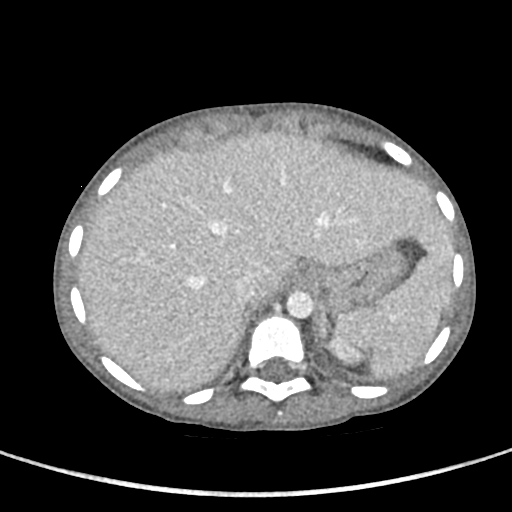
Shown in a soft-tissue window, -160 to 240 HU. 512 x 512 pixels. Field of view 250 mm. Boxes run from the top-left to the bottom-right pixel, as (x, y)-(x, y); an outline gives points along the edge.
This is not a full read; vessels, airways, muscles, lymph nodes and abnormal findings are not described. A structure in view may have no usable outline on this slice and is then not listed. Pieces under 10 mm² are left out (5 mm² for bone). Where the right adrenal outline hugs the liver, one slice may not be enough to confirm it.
CT, axial slice, 5 y, female, contrast given.
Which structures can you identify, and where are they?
- Spinal canal: (264, 358)-(286, 381)
- Esophagus: (293, 272)-(305, 283)
- Liver: outline (252, 132) (307, 138) (421, 183) (431, 193) (441, 212) (449, 230) (449, 246) (440, 253) (433, 253) (413, 235) (407, 234) (395, 238) (376, 253) (341, 266) (296, 256) (281, 289) (271, 296) (260, 296) (256, 282) (247, 275) (240, 275) (233, 281) (232, 289) (242, 308) (242, 331) (226, 367) (214, 378) (193, 387) (171, 391) (153, 389) (139, 382) (104, 351) (90, 324) (78, 279) (80, 256) (90, 229) (107, 199) (148, 160) (178, 148)
- Spleen: outline (451, 245) (449, 298) (425, 352) (406, 374) (391, 378) (375, 377) (366, 354) (337, 335) (336, 324) (353, 310) (377, 305) (409, 278) (421, 258) (428, 254) (441, 254)
- Stomach: outline (393, 244) (401, 256) (403, 273) (397, 283) (375, 303) (336, 311) (307, 289) (307, 273) (310, 269) (345, 268)
- Left adrenal gland: (318, 312)-(328, 338)
- Left kidney: (327, 338)-(365, 367)
- Bones: (69, 226)-(83, 256); (71, 288)-(85, 322); (98, 168)-(121, 194); outline (103, 357) (110, 359) (118, 365) (135, 382) (139, 384) (142, 389) (133, 388) (112, 375) (103, 364); (184, 389)-(212, 404); outline (251, 377) (256, 377) (264, 381) (273, 382) (275, 384) (288, 382) (296, 378) (302, 377) (308, 383) (309, 387) (307, 389) (291, 393) (280, 400) (274, 400) (259, 391) (243, 388) (242, 384); (249, 316)-(303, 366); (352, 386)-(386, 398); (384, 142)-(411, 164); (424, 327)-(449, 363); (436, 192)-(454, 220); (453, 254)-(463, 286)
- Skin surface: outline (266, 102) (316, 103) (355, 112) (396, 134) (431, 165) (457, 202) (471, 242) (475, 267) (475, 305) (471, 324) (461, 347) (444, 371) (416, 397) (383, 413) (331, 427) (301, 431) (225, 431) (171, 422) (117, 396) (79, 361) (69, 347) (54, 305) (53, 275) (58, 241) (66, 219) (85, 186) (105, 161) (132, 137) (158, 122) (186, 112)